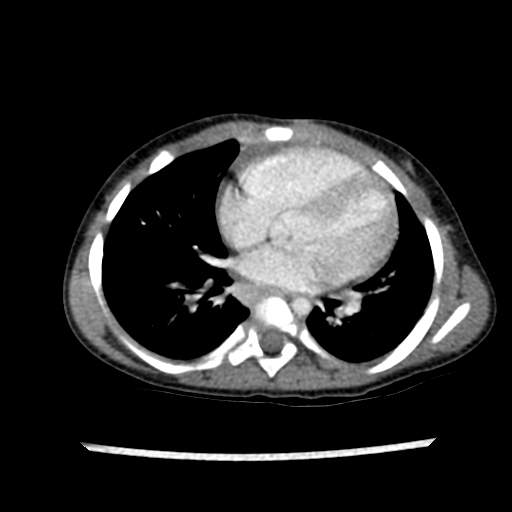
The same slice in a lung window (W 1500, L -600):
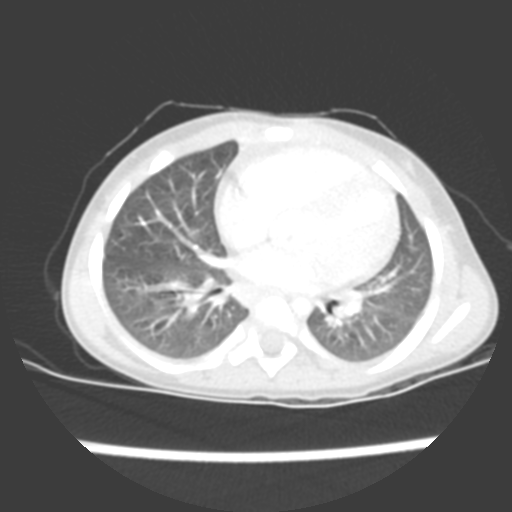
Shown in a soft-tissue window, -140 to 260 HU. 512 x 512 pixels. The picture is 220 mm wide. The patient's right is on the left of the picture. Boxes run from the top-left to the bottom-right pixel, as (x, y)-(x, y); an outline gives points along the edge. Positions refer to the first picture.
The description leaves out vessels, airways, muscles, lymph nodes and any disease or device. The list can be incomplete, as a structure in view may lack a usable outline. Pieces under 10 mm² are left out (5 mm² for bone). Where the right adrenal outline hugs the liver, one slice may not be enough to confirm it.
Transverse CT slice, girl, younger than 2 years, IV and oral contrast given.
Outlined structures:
Spinal canal at outline (265, 330) (275, 330) (280, 334) (282, 338) (282, 349) (276, 355) (266, 355) (261, 351) (259, 347) (258, 338) (260, 334). Right lung at outline (227, 140) (237, 143) (238, 152) (222, 176) (214, 200) (215, 223) (226, 255) (218, 257) (196, 245) (192, 247) (202, 261) (223, 270) (230, 279) (219, 293) (207, 298) (211, 305) (221, 307) (232, 297) (247, 309) (248, 314) (209, 351) (190, 358) (168, 357) (136, 340) (110, 308) (102, 284) (104, 244) (112, 221) (126, 198) (146, 178) (181, 156) with a hole (208, 277) (215, 284) (200, 301) (197, 310) (190, 313) (182, 304) (183, 291) (172, 289) (169, 284) (180, 281) (194, 289). The left lung is at outline (398, 194) (411, 208) (429, 244) (433, 268) (429, 296) (412, 327) (395, 346) (375, 357) (350, 361) (325, 348) (310, 331) (307, 320) (316, 308) (325, 315) (330, 327) (340, 327) (362, 311) (367, 297) (389, 290) (392, 285) (389, 280) (396, 271) (394, 269) (385, 275) (379, 273) (392, 256) (400, 237). Heart at outline (294, 146) (330, 148) (349, 154) (385, 185) (395, 203) (397, 237) (391, 252) (369, 274) (335, 291) (307, 293) (250, 279) (238, 267) (217, 226) (218, 198) (228, 181) (258, 158) (278, 148). Esophagus: (255, 286)-(282, 299). The right breast is at outline (225, 115) (239, 115) (241, 119) (215, 125) (200, 131) (149, 156) (121, 184) (108, 201) (95, 224) (88, 230) (84, 229) (85, 219) (99, 192) (114, 171) (130, 155) (166, 132) (194, 122). Left breast at outline (313, 121) (332, 123) (356, 130) (388, 142) (411, 156) (429, 175) (453, 211) (463, 231) (463, 243) (454, 245) (447, 239) (431, 202) (418, 184) (399, 165) (379, 151) (359, 141) (330, 129) (313, 125). Bones: outline (98, 234) (101, 236) (102, 239) (102, 257) (100, 266) (100, 279) (96, 290) (90, 281) (88, 261) (90, 249); (105, 184)-(129, 219); outline (128, 344) (132, 345) (138, 350) (156, 360) (173, 366) (182, 366) (190, 369) (178, 373) (163, 371) (143, 359) (130, 348); (150, 151)-(172, 172); outline (239, 326) (242, 327) (244, 333) (243, 337) (223, 353) (221, 361) (214, 367) (200, 368) (199, 366) (213, 360) (216, 357) (216, 352) (218, 349); outline (250, 330) (252, 330) (255, 333) (262, 354) (251, 354) (242, 361) (233, 364) (228, 356) (231, 352) (236, 350) (246, 341) (249, 336); (259, 344)-(295, 376); outline (272, 297) (281, 298) (292, 315) (293, 319) (291, 323) (296, 327) (296, 331) (293, 335) (273, 323) (268, 322) (265, 316) (266, 312) (264, 310) (263, 312) (260, 310) (260, 306) (269, 298); (265, 127)-(292, 140); (300, 330)-(319, 351); outline (434, 300) (437, 301) (437, 309) (435, 315) (426, 332) (415, 347) (403, 359) (392, 366) (381, 371) (372, 372) (371, 370) (385, 361) (409, 335); outline (378, 161) (381, 161) (399, 180) (405, 190) (404, 193) (397, 189) (383, 176) (373, 169) (373, 166); outline (427, 220) (435, 226) (440, 236) (442, 245) (443, 265) (441, 275) (438, 279) (432, 249) (426, 231); outline (465, 304) (469, 306) (466, 314) (438, 341) (433, 341) (434, 336) (452, 314) (461, 305). Skin surface: outline (232, 112) (342, 122) (382, 136) (419, 160) (451, 201) (491, 284) (495, 315) (483, 340) (448, 365) (349, 399) (220, 401) (178, 395) (135, 379) (93, 355) (74, 334) (62, 297) (70, 248) (90, 203) (114, 170) (143, 144) (194, 120).